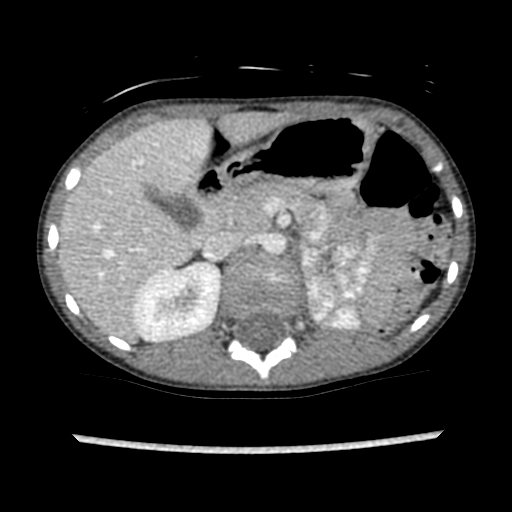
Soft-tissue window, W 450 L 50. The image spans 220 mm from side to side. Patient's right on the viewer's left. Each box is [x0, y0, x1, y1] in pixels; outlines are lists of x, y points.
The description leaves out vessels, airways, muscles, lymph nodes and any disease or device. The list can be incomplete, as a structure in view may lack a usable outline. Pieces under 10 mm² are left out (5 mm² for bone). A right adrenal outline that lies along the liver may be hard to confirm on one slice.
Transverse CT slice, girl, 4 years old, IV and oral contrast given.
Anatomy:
- Spinal canal: outline 259,310 267,310 274,313 281,322 281,332 278,340 267,349 254,349 250,347 244,341 240,332 240,323 242,319 249,313
- Liver: outline 271,110 278,110 283,115 283,121 276,128 232,151 203,172 186,191 173,191 154,184 146,189 145,195 152,203 190,231 194,256 183,265 160,268 141,281 131,310 137,341 122,339 92,321 72,295 59,255 62,215 91,163 110,146 151,123
- Gallbladder: outline 153,186 164,188 170,192 183,194 192,199 201,213 201,219 199,222 192,227 186,227 173,219 160,205 150,199 148,191
- Stomach: outline 325,114 356,116 367,126 369,150 353,182 324,184 265,175 239,182 227,174 228,161 240,150 266,140 293,120
- Pancreas: outline 262,181 290,184 308,190 314,199 315,223 306,223 302,213 286,198 273,196 267,199 260,207 259,222 256,227 241,230 232,228 230,226 230,215 237,190 241,186
- Duodenum: outline 215,168 219,169 233,184 234,198 229,211 227,224 222,229 203,239 199,239 194,235 194,230 203,222 203,214 192,191 198,181
- Small intestine: outline 337,191 352,192 365,210 394,209 399,215 400,275 397,289 385,318 366,331 327,330 317,325 308,312 307,287 298,249 316,224 320,195
- Large intestine: [213, 128, 230, 156]; outline 376,121 396,127 420,148 445,189 454,217 451,250 441,281 423,307 387,339 376,336 375,330 391,314 402,277 402,217 393,206 366,206 358,193 372,155 373,124
- Right kidney: outline 195,261 211,262 219,269 220,292 214,318 203,329 190,335 161,342 146,342 136,329 133,318 134,301 142,281 159,270 182,268
- Skeleton: [47, 225, 58, 249]; [65, 168, 80, 189]; [65, 294, 79, 314]; [109, 335, 129, 349]; outline 287,338 290,338 293,341 295,345 295,351 293,351 289,357 284,358 273,365 268,370 266,377 262,377 256,369 245,361 234,359 231,356 232,353 229,350 229,347 232,342 237,341 242,347 257,354 259,359 263,362 266,356 276,349; [411, 314, 428, 330]; [447, 262, 457, 282]; [452, 197, 462, 217]
- Outer skin contour: outline 295,95 362,95 391,102 418,118 449,153 471,201 475,252 465,290 444,324 417,352 395,367 296,391 220,392 169,387 129,374 95,354 60,319 45,293 38,270 36,244 40,211 47,191 64,162 104,121 137,102 163,97